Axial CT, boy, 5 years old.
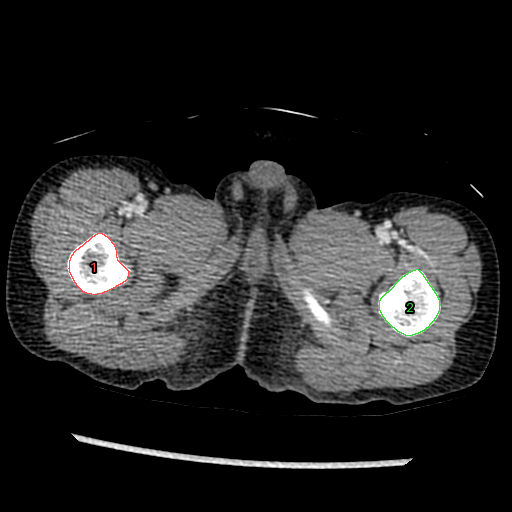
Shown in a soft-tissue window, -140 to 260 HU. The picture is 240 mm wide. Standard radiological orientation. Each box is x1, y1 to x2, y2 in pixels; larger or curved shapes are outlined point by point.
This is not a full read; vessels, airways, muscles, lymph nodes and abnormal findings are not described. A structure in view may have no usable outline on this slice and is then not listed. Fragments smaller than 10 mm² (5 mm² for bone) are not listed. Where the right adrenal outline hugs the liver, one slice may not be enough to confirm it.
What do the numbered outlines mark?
1: right proximal femur
2: left proximal femur
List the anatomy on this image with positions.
| Label | Position |
|---|---|
| Right proximal femur | outline [97, 233, 102, 233, 111, 240, 116, 249, 117, 259, 129, 272, 127, 279, 122, 283, 102, 293, 91, 294, 82, 291, 76, 285, 68, 268, 73, 252] |
| Left proximal femur | outline [415, 269, 418, 269, 423, 274, 436, 293, 440, 305, 436, 317, 428, 327, 418, 333, 405, 335, 392, 327, 382, 316, 379, 310, 379, 300, 402, 276] |
| Other bones | x1=305 y1=292 x2=329 y2=324 |
| Skin surface | outline [88, 154, 140, 158, 175, 180, 199, 190, 209, 190, 228, 175, 256, 162, 270, 161, 299, 178, 320, 200, 330, 204, 411, 192, 444, 198, 466, 207, 488, 230, 499, 267, 497, 332, 485, 367, 467, 387, 431, 399, 404, 404, 332, 405, 294, 393, 267, 389, 238, 372, 224, 373, 187, 390, 158, 384, 120, 388, 38, 357, 16, 337, 3, 302, 2, 284, 10, 240, 22, 203, 37, 179, 64, 159] |